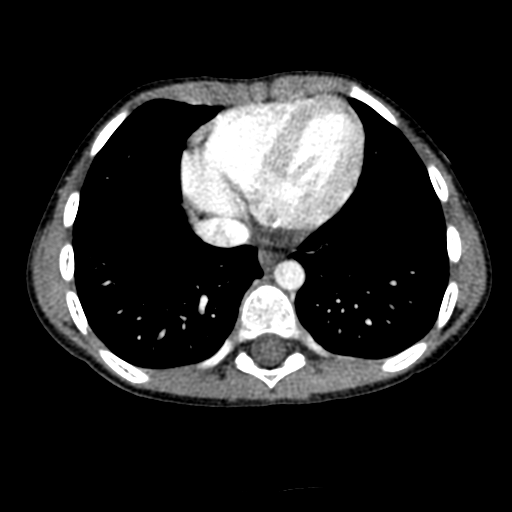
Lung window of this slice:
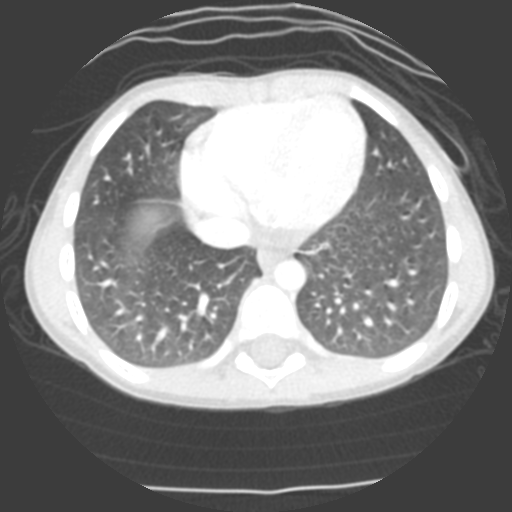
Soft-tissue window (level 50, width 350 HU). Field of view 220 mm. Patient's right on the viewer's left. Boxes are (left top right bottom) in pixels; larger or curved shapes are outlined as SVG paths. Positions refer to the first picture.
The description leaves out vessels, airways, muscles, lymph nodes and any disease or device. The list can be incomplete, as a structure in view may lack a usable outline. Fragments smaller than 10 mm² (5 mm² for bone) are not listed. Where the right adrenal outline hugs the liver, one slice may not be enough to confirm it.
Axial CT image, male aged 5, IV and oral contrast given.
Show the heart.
Outline M320 96L341 98L357 115L362 127L360 167L345 201L315 227L292 236L262 234L232 246L217 245L199 237L192 228L181 188L182 153L193 133L233 108Z.
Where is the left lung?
Outline M357 102L369 107L399 131L413 149L439 204L445 234L447 278L433 322L420 337L405 347L377 357L327 348L302 323L296 305L298 293L308 277L306 267L296 256L311 255L318 250L317 234L347 204L364 169L366 130L354 105Z.
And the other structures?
Spinal canal: (252 336 285 365)
Right lung: outline M155 100L213 110V115L198 125L183 144L176 170V204L188 229L203 243L223 249L252 248L261 271L243 292L233 324L220 345L206 357L166 366L133 363L117 354L97 334L80 299L74 251V226L81 193L95 158L129 116Z with a hole M202 293L209 300L204 313L200 314L197 305Z
Esophagus: (263 251 285 266)
Bones: (59 245 73 280); (63 193 78 225); (66 292 87 333); outline M122 113L125 114L123 119L103 145L93 154L91 152L93 145L101 131L114 118Z; outline M101 350L113 354L121 360L138 369L147 376V379L142 382H132L123 377L105 362L100 354Z; outline M226 343L229 346L226 353L217 362L205 364V362L214 357Z; outline M241 353H244L250 358L256 367L264 370H274L281 368L284 365L285 361L291 355L296 353L301 354L303 356L304 364L301 367L280 378L273 386L270 387L263 380L251 373L241 370L237 366L236 358Z; (240 286 297 337); (307 338 318 349); outline M354 87L358 88L378 101L388 110L396 122L393 123L389 121L370 105L352 96L351 92Z; outline M419 343L425 344V349L409 365L396 371H386L383 368V365L387 360L393 358Z; (429 166 447 200); (439 283 457 326); (447 227 461 261)
Skin surface: outline M294 70L336 72L365 83L405 112L440 149L477 216L487 244L492 279L481 313L466 334L435 363L390 387L355 397L299 405L204 407L149 399L116 386L68 352L48 333L38 319L28 294L26 270L32 240L66 166L101 118L126 96L144 86L186 76L247 78Z